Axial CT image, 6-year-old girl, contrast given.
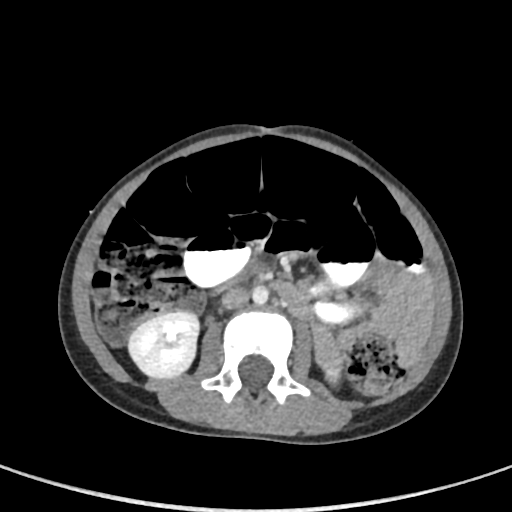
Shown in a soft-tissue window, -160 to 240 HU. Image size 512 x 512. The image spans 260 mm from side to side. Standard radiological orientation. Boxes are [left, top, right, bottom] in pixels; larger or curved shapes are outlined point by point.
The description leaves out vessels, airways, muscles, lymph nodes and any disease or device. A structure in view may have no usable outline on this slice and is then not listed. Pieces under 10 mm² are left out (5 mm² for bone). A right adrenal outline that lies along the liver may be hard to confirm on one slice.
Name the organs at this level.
Small intestine, large intestine, right kidney and left kidney.
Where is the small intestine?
Outline 362,166 385,183 405,211 419,236 431,276 434,298 431,327 423,349 412,365 406,362 386,331 369,326 361,327 345,338 340,364 323,368 318,364 311,325 290,314 286,310 287,302 270,285 274,280 286,280 300,289 309,287 319,273 306,255 282,254 273,269 251,275 215,295 186,274 183,258 188,244 208,232 229,228 234,216 262,214 282,221 301,221 353,205 358,199; 62.8 cm².
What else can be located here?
Large intestine: outline 260,133 289,136 353,160 359,167 355,199 338,209 297,219 281,219 262,212 234,214 227,211 227,227 196,235 185,244 181,253 183,274 205,293 203,311 198,315 178,310 151,317 131,330 123,347 113,349 108,346 95,328 95,307 89,283 98,243 115,211 156,166 179,156 188,157 210,146; outline 365,328 386,333 408,369 406,377 396,387 374,397 366,396 356,390 345,374 345,342 351,335; 76.2 cm²
Right kidney: outline 175,312 192,313 199,322 193,361 183,373 174,377 158,378 146,375 130,356 128,349 130,336 144,322; 9.7 cm²
Left kidney: [325, 366, 341, 388]
Bones: outline 249,312 278,314 287,321 291,328 291,348 286,359 287,371 295,382 308,390 306,395 291,393 280,402 268,388 274,366 260,353 249,353 240,360 237,372 241,385 229,401 219,391 203,387 204,380 215,377 222,369 227,325 233,318
Skin surface: outline 229,125 262,130 305,126 340,136 409,190 437,225 459,278 463,309 461,340 457,357 442,388 425,408 407,421 368,438 330,444 292,444 197,435 155,425 119,410 95,393 73,366 59,328 58,289 66,256 86,217 99,200 134,169 192,135